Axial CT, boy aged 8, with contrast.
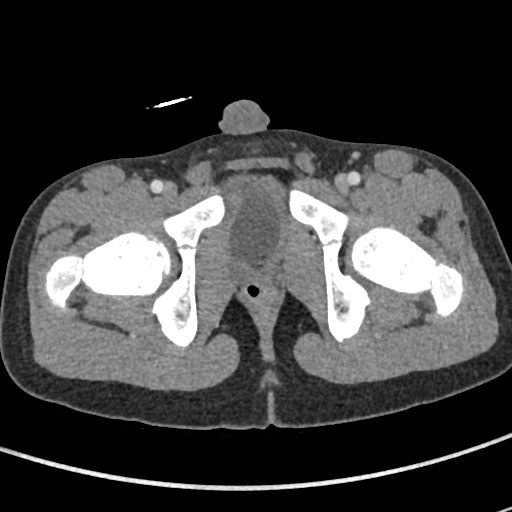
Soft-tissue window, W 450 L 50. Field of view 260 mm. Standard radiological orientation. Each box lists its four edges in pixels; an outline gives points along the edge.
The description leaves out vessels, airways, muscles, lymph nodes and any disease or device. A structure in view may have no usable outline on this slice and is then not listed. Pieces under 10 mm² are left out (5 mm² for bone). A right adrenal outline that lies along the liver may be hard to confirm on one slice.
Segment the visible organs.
- Right proximal femur: outline (127, 232) (149, 234) (162, 244) (169, 265) (160, 288) (144, 296) (109, 295) (97, 293) (80, 281) (68, 297) (65, 308) (59, 309) (49, 300) (45, 287) (46, 274) (58, 259) (83, 256)
- Urinary bladder: outline (239, 175) (273, 177) (281, 183) (285, 192) (288, 214) (285, 252) (277, 276) (271, 279) (243, 279) (233, 273) (228, 263) (224, 184)
- Rectum: outline (254, 281) (269, 281) (278, 288) (279, 296) (277, 303) (274, 309) (269, 314) (263, 314) (255, 309) (242, 294) (240, 289) (241, 286) (246, 282)
- Left proximal femur: outline (379, 226) (402, 232) (434, 259) (460, 272) (463, 281) (462, 297) (451, 315) (440, 316) (432, 295) (427, 291) (394, 291) (362, 277) (355, 270) (351, 261) (354, 242) (365, 232)
- Other bones: outline (211, 196) (218, 196) (221, 199) (223, 215) (216, 224) (204, 228) (197, 238) (193, 258) (197, 326) (191, 341) (181, 346) (164, 333) (153, 311) (156, 300) (182, 273) (180, 253) (164, 222); outline (294, 190) (323, 202) (347, 218) (337, 253) (337, 264) (344, 275) (365, 290) (369, 302) (356, 332) (341, 340) (332, 334) (328, 326) (324, 247) (314, 228) (293, 216) (290, 210) (290, 194)
- Skin surface: outline (239, 101) (257, 105) (282, 128) (337, 140) (418, 148) (443, 158) (461, 171) (482, 197) (510, 251) (510, 372) (442, 401) (384, 417) (311, 429) (168, 429) (88, 415) (38, 399) (22, 390) (1, 367) (1, 275) (16, 230) (31, 203) (54, 181) (89, 164) (156, 154) (197, 140) (209, 134) (225, 110)